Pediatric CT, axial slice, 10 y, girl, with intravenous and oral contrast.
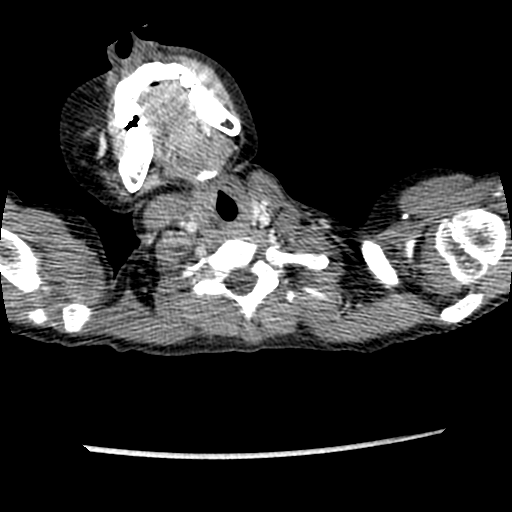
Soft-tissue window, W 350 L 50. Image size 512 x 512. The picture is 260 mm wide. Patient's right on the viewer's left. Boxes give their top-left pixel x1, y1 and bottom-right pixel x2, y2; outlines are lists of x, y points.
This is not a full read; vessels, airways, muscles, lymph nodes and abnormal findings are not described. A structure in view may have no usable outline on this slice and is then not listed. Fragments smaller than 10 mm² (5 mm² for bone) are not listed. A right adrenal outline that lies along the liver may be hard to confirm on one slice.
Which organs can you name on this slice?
Spinal canal and esophagus.
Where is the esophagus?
At x1=224 y1=220 x2=251 y2=238.
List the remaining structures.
- Spinal canal: x1=225 y1=268 x2=256 y2=294
- Bones: outline [4, 230, 17, 236, 27, 246, 35, 260, 35, 273, 39, 280, 39, 284, 35, 289, 31, 291, 25, 291, 21, 289, 1, 273, 1, 265, 13, 264, 19, 259, 19, 252, 17, 248, 11, 241, 3, 236, 2, 232]; x1=30 y1=310 x2=44 y2=321; x1=64 y1=304 x2=87 y2=331; outline [153, 62, 176, 63, 188, 68, 209, 94, 236, 118, 239, 123, 238, 132, 229, 135, 204, 121, 194, 109, 194, 102, 189, 90, 176, 79, 152, 81, 136, 99, 135, 114, 124, 127, 121, 127, 114, 112, 116, 87, 138, 68]; x1=119 y1=118 x2=153 y2=191; x1=193 y1=261 x2=203 y2=268; outline [228, 240, 242, 240, 252, 244, 254, 246, 254, 250, 251, 258, 244, 265, 235, 267, 224, 275, 222, 279, 222, 284, 225, 289, 224, 291, 220, 293, 197, 292, 195, 290, 197, 283, 203, 280, 212, 279, 215, 276, 214, 269, 207, 260]; x1=200 y1=172 x2=213 y2=179; outline [271, 247, 275, 247, 279, 251, 287, 254, 322, 255, 326, 258, 327, 263, 320, 269, 291, 261, 280, 265, 271, 263, 270, 265, 277, 273, 277, 284, 261, 299, 250, 313, 245, 313, 242, 310, 237, 297, 248, 294, 254, 288, 258, 277, 254, 272, 253, 267, 258, 262, 270, 262, 267, 259, 266, 252]; outline [368, 242, 375, 244, 380, 248, 384, 257, 395, 274, 396, 279, 394, 283, 385, 283, 377, 277, 371, 270, 364, 256, 364, 245]; outline [467, 210, 482, 210, 495, 215, 500, 219, 505, 231, 505, 245, 499, 259, 487, 267, 480, 279, 472, 283, 464, 283, 455, 277, 436, 247, 436, 235, 442, 223, 451, 221]; outline [471, 294, 478, 294, 481, 297, 479, 303, 471, 312, 457, 321, 448, 321, 443, 318, 442, 313, 445, 309, 455, 305]
- Skin surface: outline [139, 40, 196, 50, 227, 70, 251, 113, 261, 163, 292, 196, 344, 222, 361, 220, 386, 189, 421, 170, 449, 168, 494, 177, 510, 210, 510, 296, 466, 325, 370, 352, 270, 349, 161, 356, 100, 346, 63, 346, 37, 341, 17, 332, 1, 302, 1, 210, 9, 201, 19, 199, 59, 204, 77, 211, 93, 225, 113, 260, 123, 259, 133, 247, 134, 233, 130, 223, 89, 195, 68, 170, 60, 147, 59, 120, 69, 95, 103, 70, 114, 55]